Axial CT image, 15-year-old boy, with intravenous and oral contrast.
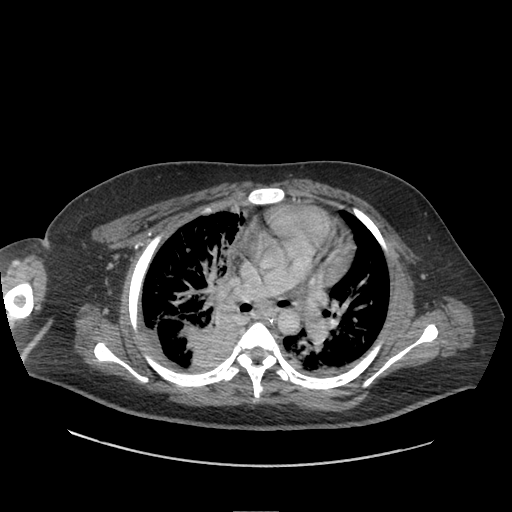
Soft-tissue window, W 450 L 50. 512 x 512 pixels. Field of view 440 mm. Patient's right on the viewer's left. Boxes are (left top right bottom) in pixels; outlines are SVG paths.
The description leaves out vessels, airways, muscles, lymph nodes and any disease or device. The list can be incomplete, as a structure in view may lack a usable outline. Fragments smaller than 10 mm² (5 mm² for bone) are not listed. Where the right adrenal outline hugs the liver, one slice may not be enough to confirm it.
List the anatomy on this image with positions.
Vertebral canal: outline M254 346H260L264 349V358L258 360L252 359L249 356L248 352L250 348Z
Right lung: outline M217 212L236 214L241 222H237L231 241L222 234L219 244L207 249L209 258L199 262L205 285L195 287L185 280L187 288L174 292L175 298L170 302L174 306L194 299L200 304L197 311L202 314L198 322L185 318L180 321L177 336L184 340L183 352L189 355L188 363L181 365L165 354L158 325L149 326L144 320V281L154 257L179 228L200 216Z
Left lung: outline M287 336H297L299 338L297 346L300 350L298 353L290 350L289 351L284 346V339Z; outline M342 212L353 215L381 248L389 276L387 312L377 336L360 356L339 366L323 364L310 367L306 364V357L311 352H320L324 343L338 331L352 300L349 296L340 301L330 295L332 287L350 268L357 248L352 231L341 216Z
Heart: outline M284 203L321 207L351 234V261L344 272L324 289V303L317 308L306 306L296 288L264 299L242 300L230 286L236 269L237 243L243 231L268 208Z
Esophagus: outline M264 313H270L275 316L276 324L274 326H269L263 322L261 318Z
Bone: outline M21 283H26L30 286L32 290L33 307L26 316L22 318L10 319L6 308L5 294L9 290Z; outline M100 342L117 358L128 365L137 374L147 378V380L142 381L138 379L129 370L117 362L108 360L100 361L95 356L94 353V348Z; outline M158 237L159 240L153 250V253L147 264L140 284L136 308V324L134 328L130 320L128 305L131 277L134 272L136 264L145 249L154 239Z; outline M258 322L270 333L282 357L297 372L313 378H329L344 374L377 346L379 348L369 364L356 377L342 385L327 389L304 387L294 383L289 377L286 380L283 379L278 373L283 368L277 358L261 376L262 389L258 397L254 395L250 375L240 364L237 356L230 366L238 370L230 379H221L201 386H180L164 378L146 358L147 356L177 374L205 373L225 361L244 333Z with a hole M258 345L274 353L263 360L262 366H252L246 354H237L243 348Z; outline M264 188L279 189L283 192V196L278 201L269 203H254L249 199L253 191Z; outline M355 209L360 211L372 221L378 229L385 244V247L379 242L367 226L355 214Z; outline M429 324H433L438 332L437 335L431 341L422 342L413 346L399 359L390 364L388 367L379 373L369 384L364 385V383L376 373L390 358L415 343L420 338L423 331Z
Body surface (skin): outline M188 160L237 164L314 160L350 162L388 172L417 189L439 215L501 308L499 333L477 382L469 389L370 425L343 429L248 431L198 427L129 415L34 377L22 360L2 298L0 247L40 236L74 198L118 174L141 166Z